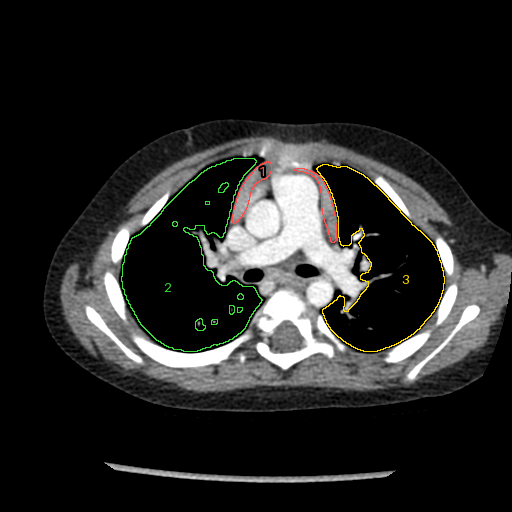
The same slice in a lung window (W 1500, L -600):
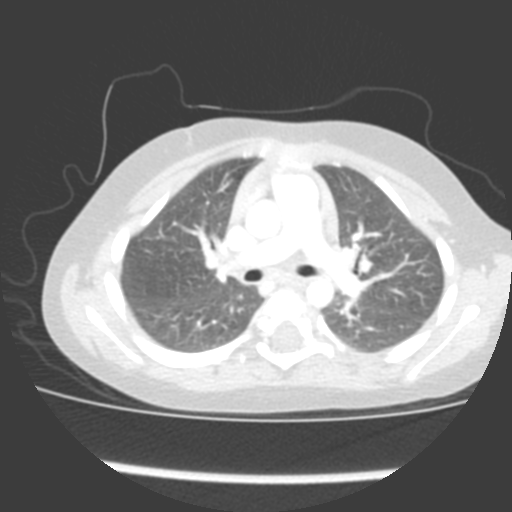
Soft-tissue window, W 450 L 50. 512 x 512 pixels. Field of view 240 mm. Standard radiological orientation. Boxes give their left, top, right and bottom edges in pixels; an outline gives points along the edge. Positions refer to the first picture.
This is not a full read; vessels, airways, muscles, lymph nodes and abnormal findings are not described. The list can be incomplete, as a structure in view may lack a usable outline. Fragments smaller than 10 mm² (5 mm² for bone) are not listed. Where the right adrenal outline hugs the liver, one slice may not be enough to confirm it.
Axial CT image, male aged 4, IV and oral contrast given.
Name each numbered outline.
1: thymus
2: right lung
3: left lung
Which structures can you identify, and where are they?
[{"structure": "vertebral canal", "location": ["left=273, top=324, right=299, bottom=351"]},
{"structure": "right lung", "location": ["outline (233, 158) (254, 158) (256, 162) (237, 186) (223, 236) (213, 232) (207, 234) (203, 225) (183, 229) (197, 237) (203, 264) (220, 284) (226, 285) (235, 280) (243, 286) (253, 286) (262, 300) (245, 328) (232, 339) (197, 351) (173, 349) (156, 340) (140, 324) (130, 307) (121, 281) (124, 255) (131, 238) (148, 226) (189, 182) (207, 168)"]},
{"structure": "left lung", "location": ["outline (322, 164) (347, 166) (367, 177) (432, 242) (441, 262) (444, 283) (434, 311) (413, 334) (377, 351) (363, 351) (343, 341) (330, 329) (322, 313) (322, 309) (339, 295) (344, 297) (343, 309) (347, 311) (368, 285) (360, 275) (371, 265) (358, 243) (364, 235) (361, 228) (351, 236) (349, 245) (340, 244) (334, 200) (316, 169)"]},
{"structure": "thymus", "location": ["outline (266, 161) (271, 163) (271, 171) (269, 175) (254, 185) (251, 190) (248, 204) (244, 213) (238, 221) (233, 223) (233, 209) (241, 186) (253, 170) (257, 166)", "outline (295, 168) (304, 168) (310, 170) (319, 175) (323, 180) (329, 193) (335, 215) (336, 240) (334, 242) (330, 241) (328, 230) (324, 222) (321, 208) (320, 187) (317, 180) (308, 173) (293, 170)"]},
{"structure": "esophagus", "location": ["left=275, top=272, right=307, bottom=289"]},
{"structure": "bone", "location": ["outline (88, 306) (92, 308) (100, 316) (106, 326) (118, 340) (141, 359) (140, 362) (137, 362) (130, 358) (107, 334) (88, 318) (86, 313) (86, 307)", "outline (107, 273) (110, 273) (113, 276) (119, 287) (124, 303) (124, 319) (114, 309) (109, 300) (104, 283) (104, 278)", "left=111, top=228, right=128, bottom=262", "outline (246, 335) (247, 338) (238, 344) (226, 358) (217, 363) (209, 363) (206, 365) (194, 367) (172, 367) (161, 363) (144, 352) (134, 340) (135, 337) (139, 337) (166, 350) (183, 354) (195, 354) (225, 346)", "outline (166, 194) (167, 199) (161, 208) (149, 221) (143, 224) (142, 220) (147, 212) (158, 200)", "outline (280, 290) (293, 293) (304, 304) (305, 309) (298, 317) (309, 320) (311, 336) (316, 342) (331, 346) (333, 354) (330, 357) (320, 351) (312, 353) (283, 368) (264, 357) (258, 351) (257, 345) (259, 343) (264, 343) (275, 354) (299, 351) (306, 346) (305, 338) (300, 333) (298, 327) (289, 319) (282, 320) (270, 333) (264, 331) (258, 325) (260, 318) (265, 317) (268, 320) (272, 318) (270, 315) (264, 313) (263, 309) (271, 297)", "outline (319, 316) (321, 317) (333, 337) (343, 346) (342, 349) (340, 349) (338, 345) (330, 337) (321, 332) (318, 328) (317, 320)", "outline (379, 177) (383, 179) (397, 194) (407, 209) (409, 214) (408, 215) (393, 201) (376, 182) (376, 180)", "outline (426, 332) (429, 334) (426, 340) (410, 355) (396, 362) (387, 361) (386, 359) (389, 356) (390, 352) (397, 346) (419, 334)", "outline (470, 305) (475, 305) (479, 308) (477, 315) (473, 319) (464, 324) (420, 368) (413, 378) (409, 378) (408, 374) (447, 339) (458, 324) (463, 311)", "left=436, top=238, right=453, bottom=274", "left=437, top=285, right=457, bottom=323"]},
{"structure": "body surface (skin)", "location": ["outline (224, 119) (281, 123) (345, 122) (392, 132) (437, 159) (477, 206) (510, 232) (510, 303) (489, 358) (474, 380) (445, 395) (379, 407) (279, 413) (194, 411) (163, 407) (136, 398) (93, 375) (63, 351) (46, 322) (44, 288) (50, 263) (66, 232) (106, 180) (135, 152) (176, 130)"]}]